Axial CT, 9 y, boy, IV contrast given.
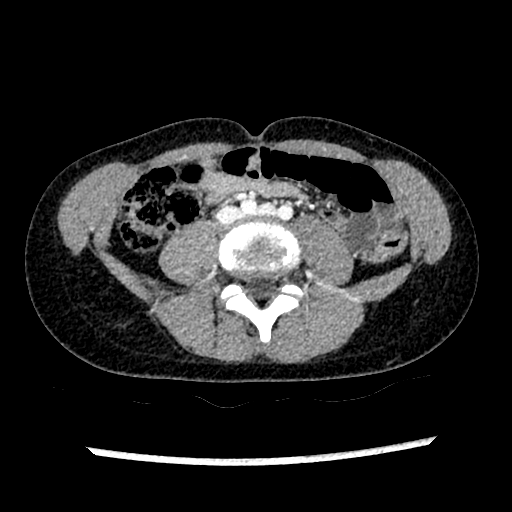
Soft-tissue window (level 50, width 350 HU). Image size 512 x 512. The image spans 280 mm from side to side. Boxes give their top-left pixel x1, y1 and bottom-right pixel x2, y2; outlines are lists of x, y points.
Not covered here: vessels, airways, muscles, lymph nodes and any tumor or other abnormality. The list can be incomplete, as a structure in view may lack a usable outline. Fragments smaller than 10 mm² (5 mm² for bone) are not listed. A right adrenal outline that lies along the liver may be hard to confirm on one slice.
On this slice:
| Structure | Location |
|---|---|
| Large bowel | outline [186, 160, 197, 162, 205, 169, 199, 182, 203, 194, 201, 216, 166, 236, 153, 251, 137, 253, 130, 250, 120, 240, 116, 227, 116, 213, 124, 191, 145, 169]; outline [404, 229, 406, 229, 409, 234, 409, 244, 402, 253, 384, 262, 369, 262, 362, 259, 375, 249, 376, 244, 379, 240, 398, 236] |
| Small bowel | outline [244, 144, 265, 144, 287, 152, 330, 156, 370, 165, 382, 176, 395, 200, 403, 220, 402, 230, 396, 235, 380, 237, 370, 252, 355, 257, 338, 231, 317, 210, 325, 208, 345, 216, 351, 214, 329, 195, 295, 180, 290, 183, 301, 190, 306, 199, 265, 197, 253, 190, 244, 190, 208, 207, 201, 186, 208, 171, 200, 160] |
| Bone | outline [258, 222, 280, 226, 294, 237, 298, 247, 296, 261, 284, 264, 282, 259, 286, 253, 285, 248, 266, 235, 257, 235, 243, 249, 236, 249, 233, 252, 237, 260, 237, 265, 230, 269, 226, 268, 220, 261, 221, 242, 234, 228, 244, 224]; outline [230, 285, 238, 286, 245, 296, 260, 310, 267, 308, 282, 293, 285, 286, 294, 285, 300, 289, 301, 293, 295, 296, 297, 304, 290, 310, 281, 313, 275, 319, 271, 326, 269, 339, 263, 341, 260, 337, 258, 328, 248, 317, 226, 306, 226, 299, 223, 297, 222, 292] |
| Body surface (skin) | outline [298, 116, 336, 120, 394, 142, 433, 165, 458, 193, 475, 233, 478, 276, 464, 317, 442, 343, 407, 365, 369, 375, 315, 381, 200, 382, 132, 377, 105, 371, 75, 356, 53, 337, 38, 316, 29, 294, 25, 246, 36, 206, 61, 171, 91, 152, 183, 120, 222, 118, 258, 131, 278, 120] |